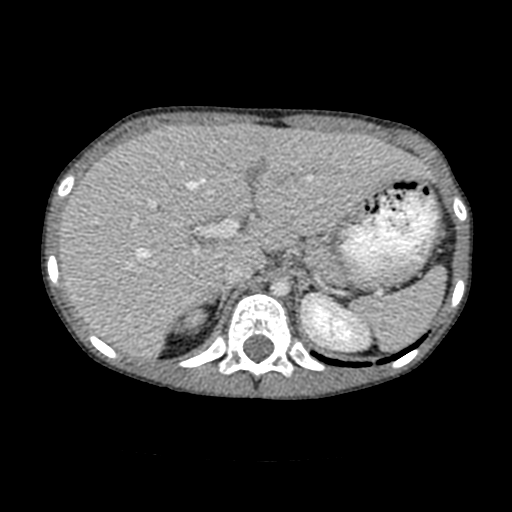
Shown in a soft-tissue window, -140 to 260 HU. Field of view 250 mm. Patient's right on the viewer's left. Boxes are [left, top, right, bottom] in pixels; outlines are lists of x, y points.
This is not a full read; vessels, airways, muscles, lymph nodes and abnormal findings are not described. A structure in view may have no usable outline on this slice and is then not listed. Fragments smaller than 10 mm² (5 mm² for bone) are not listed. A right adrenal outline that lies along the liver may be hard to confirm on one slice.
Pediatric CT, axial slice, girl, 8 years old, with intravenous contrast.
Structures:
The liver is at outline 184,123 242,123 371,135 421,160 430,176 384,179 337,219 279,247 262,249 262,258 250,275 239,282 222,280 209,299 190,308 172,323 155,356 139,357 103,339 76,311 62,279 58,247 60,220 72,191 102,156 152,128. Right kidney at [184, 309, 206, 326]. The right adrenal gland is at outline 228,285 231,286 230,293 222,305 215,321 221,297 219,296 213,304 206,307 204,307 203,304 207,303 215,295 220,287. The spinal canal is at outline 255,334 264,334 267,336 274,344 276,349 273,354 258,362 248,357 242,350 242,345 244,342 249,337. Left adrenal gland at outline 296,265 298,265 323,291 308,286 301,294 299,301. The left kidney is at outline 314,292 327,296 359,317 370,331 369,346 356,351 338,351 314,342 307,335 300,320 302,299 304,295. Pancreas at outline 320,248 326,250 334,257 339,266 344,282 338,281 325,275 307,262 306,257 308,253. Stomach at outline 400,178 428,182 441,204 440,230 433,251 421,270 403,283 377,287 372,291 351,287 346,284 340,264 326,245 325,237 374,188. Spleen: outline 439,264 446,269 446,282 440,305 431,321 411,342 393,352 383,351 368,324 348,306 358,298 383,296 406,289. Bones: [47, 256, 58, 282]; [58, 176, 73, 196]; [90, 336, 115, 357]; outline 219,337 223,340 225,344 225,351 220,356 195,367 186,367 181,364 183,361 205,351; outline 255,294 272,298 284,311 290,340 285,356 293,368 289,375 276,370 257,374 246,369 238,369 230,373 219,370 219,365 228,356 228,335 237,305 244,298 with a hole 253,332 264,334 274,343 272,354 258,364 248,358 242,350 244,340; outline 296,342 300,342 308,355 323,367 320,370 309,369 300,365 295,360 290,354 290,352; [393, 350, 417, 367]; [452, 280, 463, 305]; [454, 198, 466, 220]. Skin surface: outline 171,105 355,112 410,126 439,148 471,209 471,281 459,316 420,363 395,378 340,395 296,400 251,399 196,395 145,383 105,367 78,345 54,309 42,277 42,228 50,192 67,164 114,123 139,110.